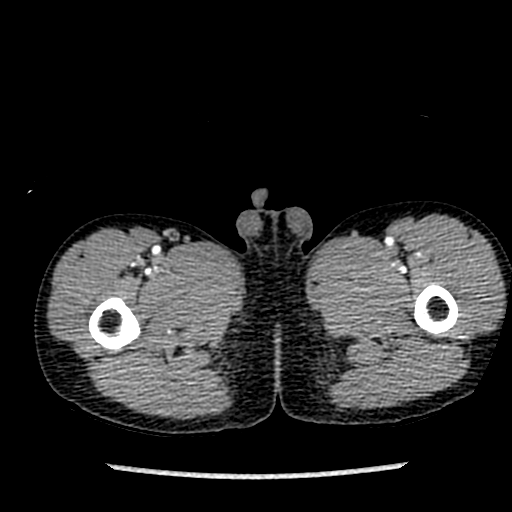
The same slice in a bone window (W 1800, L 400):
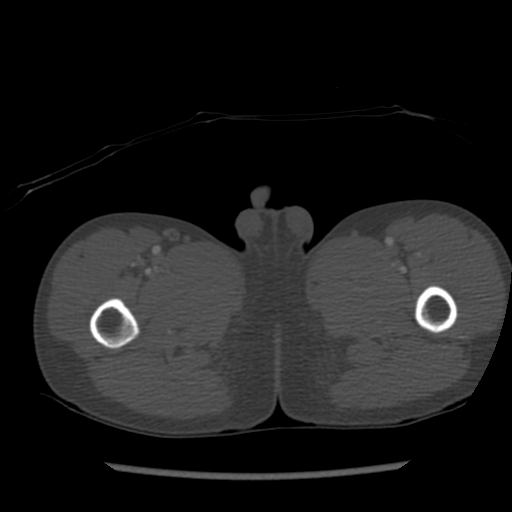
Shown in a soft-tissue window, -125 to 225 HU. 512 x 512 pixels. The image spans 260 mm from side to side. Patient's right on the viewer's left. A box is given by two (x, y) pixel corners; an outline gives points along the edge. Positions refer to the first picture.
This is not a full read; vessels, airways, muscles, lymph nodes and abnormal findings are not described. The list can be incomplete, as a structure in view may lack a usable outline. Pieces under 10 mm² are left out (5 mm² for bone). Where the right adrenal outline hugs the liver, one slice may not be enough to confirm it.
Pediatric CT, axial slice, 8 y, boy, IV and oral contrast given.
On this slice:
| Structure | Location |
|---|---|
| Gonads (testes) | (238, 211)-(262, 237); (286, 209)-(310, 237); 2.7 cm² |
| Bones | (89, 297)-(139, 349); (414, 284)-(459, 333) |
| Skin surface | outline (257, 196) (263, 196) (277, 206) (299, 205) (305, 208) (318, 232) (325, 232) (367, 208) (415, 200) (451, 204) (482, 221) (510, 255) (510, 300) (489, 359) (469, 393) (432, 415) (383, 427) (325, 427) (276, 413) (247, 429) (206, 436) (166, 437) (130, 431) (94, 419) (55, 392) (38, 360) (34, 311) (44, 272) (70, 234) (102, 216) (135, 213) (181, 220) (220, 240) (231, 242) (237, 232) (235, 218) |